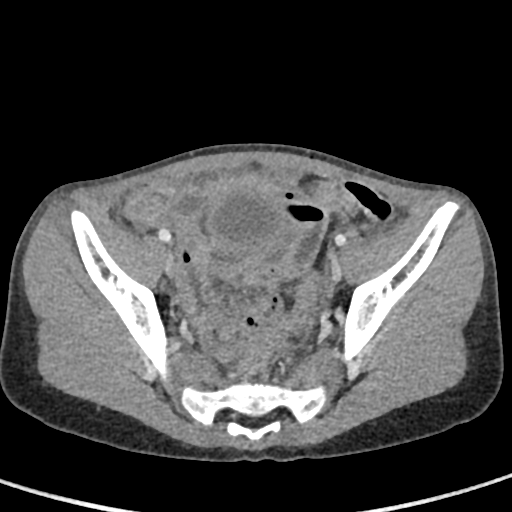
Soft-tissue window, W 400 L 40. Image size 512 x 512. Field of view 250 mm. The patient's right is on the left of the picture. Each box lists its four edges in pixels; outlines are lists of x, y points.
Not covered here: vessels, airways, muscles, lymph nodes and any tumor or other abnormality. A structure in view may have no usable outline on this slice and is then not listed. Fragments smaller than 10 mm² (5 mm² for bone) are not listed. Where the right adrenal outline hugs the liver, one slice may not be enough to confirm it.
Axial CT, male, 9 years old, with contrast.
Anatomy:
Large intestine: left=123, top=177, right=173, bottom=229; outline (313, 270) (319, 272) (321, 279) (317, 291) (313, 324) (308, 339) (302, 347) (296, 347) (291, 350) (274, 349) (270, 342) (270, 334) (286, 313) (295, 306) (296, 290) (303, 277); left=312, top=180, right=395, bottom=223. Small intestine at outline (254, 163) (301, 169) (303, 174) (298, 180) (299, 187) (327, 212) (328, 220) (309, 269) (281, 283) (283, 309) (267, 339) (244, 344) (234, 360) (220, 363) (199, 345) (180, 305) (175, 281) (176, 242) (165, 224) (176, 195) (174, 175) with a hole (238, 184) (263, 188) (276, 205) (281, 223) (278, 235) (268, 245) (241, 254) (216, 246) (204, 224) (204, 213) (210, 200) (220, 191). Urinary bladder at outline (241, 186) (254, 187) (266, 194) (275, 209) (278, 228) (274, 237) (266, 244) (255, 249) (236, 251) (226, 249) (214, 241) (206, 224) (206, 212) (217, 196). Rectum: left=237, top=345, right=273, bottom=377. Bones: outline (74, 211) (86, 216) (118, 267) (153, 294) (166, 342) (164, 377) (90, 277) (72, 226) (71, 215); outline (246, 384) (277, 387) (293, 392) (321, 388) (324, 400) (319, 410) (303, 422) (297, 418) (290, 407) (279, 404) (255, 415) (246, 415) (232, 407) (223, 406) (214, 412) (211, 422) (205, 424) (196, 419) (183, 403) (183, 393) (186, 388) (207, 393); outline (275, 422) (279, 423) (279, 429) (277, 431) (269, 430) (257, 439) (251, 439) (245, 434) (241, 433) (232, 435) (229, 433) (227, 429) (230, 423) (234, 423) (244, 428) (247, 428) (252, 432) (255, 432); outline (447, 202) (453, 202) (457, 208) (431, 261) (390, 308) (365, 345) (350, 359) (346, 359) (345, 321) (354, 290) (393, 266) (413, 245) (434, 213). Skin surface: outline (240, 143) (284, 144) (324, 152) (384, 174) (448, 186) (472, 202) (487, 230) (495, 259) (503, 347) (501, 383) (485, 410) (441, 433) (374, 451) (294, 461) (213, 462) (135, 453) (70, 435) (37, 421) (1, 395) (1, 316) (12, 258) (26, 223) (41, 201) (65, 184) (116, 174) (197, 148).